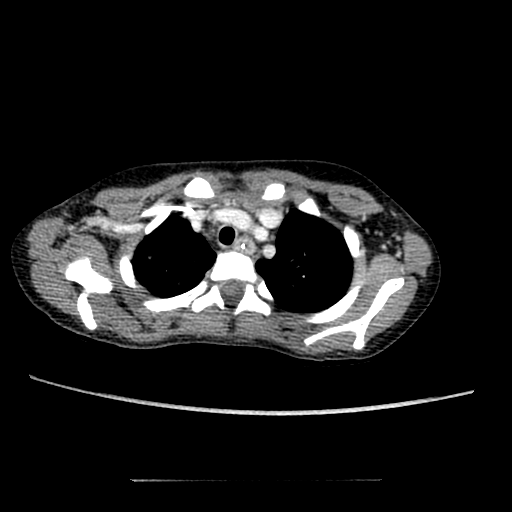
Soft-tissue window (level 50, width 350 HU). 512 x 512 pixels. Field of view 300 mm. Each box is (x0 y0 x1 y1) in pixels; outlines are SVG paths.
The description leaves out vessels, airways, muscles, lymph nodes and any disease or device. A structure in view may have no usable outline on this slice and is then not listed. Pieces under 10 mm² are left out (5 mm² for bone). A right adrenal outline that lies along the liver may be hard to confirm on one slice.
Transverse CT slice, male, 7 years old, IV contrast given.
Anatomy:
- Spinal canal: (220 280 243 304)
- Right lung: outline M171 216L186 220L191 229L203 237L214 252L215 258L200 280L191 288L175 295L162 296L153 293L138 280L132 261L143 240Z
- Left lung: outline M292 210L319 218L335 228L351 258V277L344 293L334 303L316 311H292L281 307L256 269L259 260H270L276 254L278 231Z
- Esophagus: (234 236 255 253)
- Skeleton: outline M85 258L89 260L90 266L95 272L106 278L111 283V289L108 292H89L86 296L87 302L91 308L93 319L96 324V326L92 329H90L84 323L77 309V299L82 293L85 292V288L78 282L68 279L65 273L70 264Z; (119 256 135 287); outline M203 281L205 282L206 286L204 290L195 298L197 299L205 295L215 285L217 286L220 297L223 301L222 308L214 302L199 311H195L192 308L193 303L190 302L187 306H180L170 310H162L157 312L149 309L144 304L145 302L150 300L167 299L184 294L195 288Z; (145 211 169 233); (184 177 213 197); (210 251 256 281); outline M248 284L253 287V291L257 297L269 307V313L265 314L248 309H244L235 313L238 304L244 296L245 289Z; (258 281 271 299); (262 183 284 199); (299 198 319 215); outline M393 278H402L404 282L403 285L388 297L381 309L371 318L365 329L363 335L364 342L360 348L358 349L353 346L356 334L351 330L331 333L311 343L306 344L304 341L315 334L329 328L349 323L363 316L368 311L382 285L389 279Z; outline M356 286L359 287L355 299L340 316L327 322L309 321L315 315L329 309L336 304Z; (344 227 359 256)
- Outer skin contour: outline M277 158L332 162L359 172L396 202L433 242L440 265L435 294L422 314L382 352L366 359L320 362L263 348L208 343L121 349L64 330L28 299L18 283L11 262L12 245L18 233L43 211L110 174L133 166L161 162Z